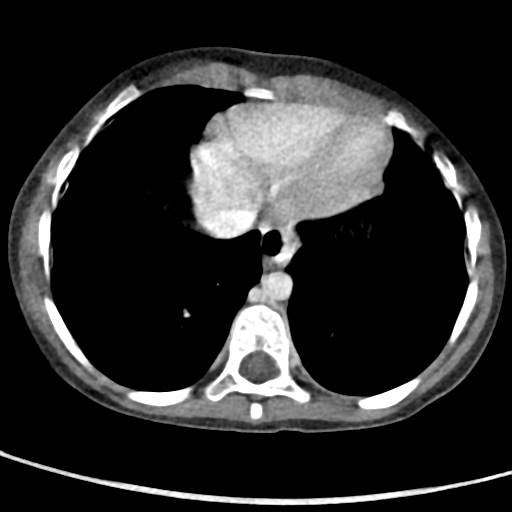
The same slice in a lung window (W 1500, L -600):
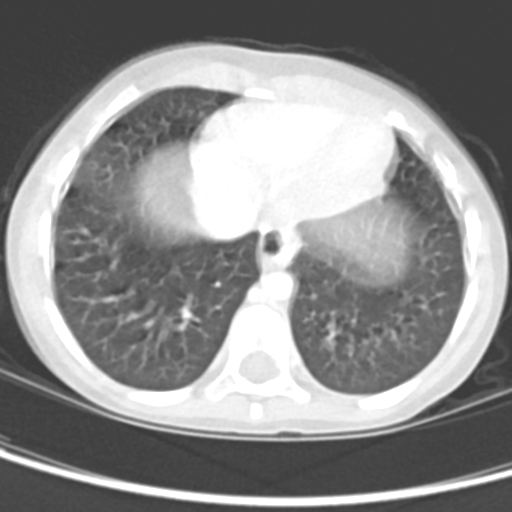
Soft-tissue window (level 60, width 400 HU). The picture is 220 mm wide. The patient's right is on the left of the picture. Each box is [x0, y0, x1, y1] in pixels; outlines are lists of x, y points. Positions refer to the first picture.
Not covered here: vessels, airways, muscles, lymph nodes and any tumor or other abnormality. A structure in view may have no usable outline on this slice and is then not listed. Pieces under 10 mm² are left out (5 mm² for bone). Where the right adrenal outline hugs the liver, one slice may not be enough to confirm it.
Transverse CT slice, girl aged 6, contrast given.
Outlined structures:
- Spinal canal: outline 255,352 260,352 267,355 273,363 273,372 271,376 261,382 253,382 248,380 245,378 241,371 241,364 243,359 248,354
- Right lung: outline 176,86 221,90 239,97 213,112 185,149 153,157 139,183 140,212 147,212 167,230 210,240 234,240 257,232 260,273 247,290 219,350 203,373 183,387 155,391 131,387 107,375 90,360 70,330 54,298 53,223 83,153 127,108 156,90 with a hole 185,305 192,317 181,330 181,309
- Left lung: outline 396,132 428,163 443,186 447,203 461,231 465,288 445,342 418,373 378,393 343,393 323,385 312,375 294,342 289,311 298,284 289,267 297,254 312,241 339,251 371,272 383,273 391,267 398,273 406,235 402,224 392,220 392,213 382,201 388,189 388,170 396,160
- Heart: outline 274,101 345,108 370,116 385,126 391,137 391,152 380,178 361,200 326,215 286,213 265,200 207,148 201,132 216,113 239,104
- Esophagus: outline 272,227 283,228 287,232 290,240 289,252 285,258 280,261 267,260 263,256 260,248 260,239 262,233 265,230
- Liver: outline 198,146 204,147 254,192 260,198 261,205 257,209 223,209 200,222 196,216 193,203 191,160 191,152
- Bones: [38, 214, 49, 263]; outline 46,299 48,299 55,307 74,344 83,355 88,364 86,365 82,363 68,349 57,333 45,306; [52, 149, 77, 190]; outline 131,85 134,86 138,91 137,95 98,125 97,124 100,117 106,112 110,104 120,95 120,93 123,90; outline 188,388 189,390 187,395 181,401 174,404 163,406 139,402 132,399 129,396 129,394 132,392 172,392; outline 256,305 266,306 281,318 290,342 287,358 288,375 308,395 306,401 300,402 282,394 264,395 237,390 229,391 215,401 207,396 207,388 219,377 229,359 229,346 237,318 245,309 with a hole 260,347 277,361 281,374 262,384 253,384 243,378 237,370 241,359; [246, 89, 272, 98]; [251, 404, 261, 418]; outline 416,379 419,380 416,386 402,399 390,406 384,408 366,409 359,404 361,400 387,392; [385, 113, 411, 131]; [435, 157, 458, 189]; outline 474,281 476,282 477,287 477,295 475,302 463,327 454,340 451,341 452,333 464,304 468,288; outline 469,210 476,211 477,218 480,223 480,237 476,246 475,261 473,265 472,254 468,245 467,227 465,219 465,215
- Skin surface: outline 194,46 228,46 312,56 361,70 389,84 418,105 473,167 495,207 510,249 510,255 507,254 510,282 483,352 467,375 444,395 409,417 367,429 327,433 214,431 157,423 110,409 72,387 38,354 20,318 6,257 8,225 20,188 54,136 105,83 141,60